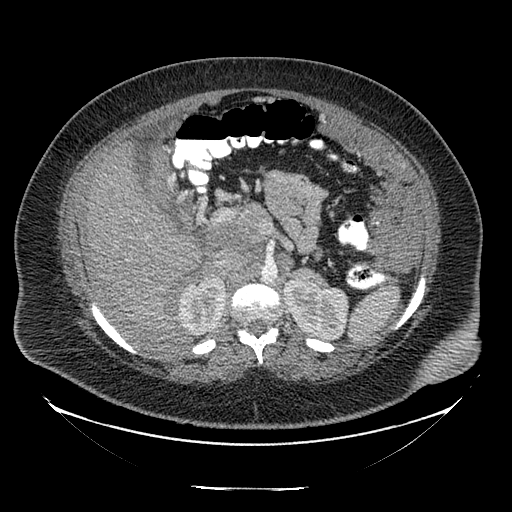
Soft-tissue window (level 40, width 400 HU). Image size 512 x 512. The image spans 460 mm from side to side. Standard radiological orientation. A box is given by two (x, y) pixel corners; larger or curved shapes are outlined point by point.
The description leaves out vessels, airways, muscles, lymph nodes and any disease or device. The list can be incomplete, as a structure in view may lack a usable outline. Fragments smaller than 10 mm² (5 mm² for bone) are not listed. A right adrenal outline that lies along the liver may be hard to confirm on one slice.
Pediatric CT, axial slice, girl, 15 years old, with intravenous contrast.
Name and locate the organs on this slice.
The liver is at outline (134, 140) (137, 141) (132, 168) (134, 186) (179, 228) (194, 236) (200, 245) (198, 265) (174, 283) (168, 296) (170, 319) (180, 340) (151, 335) (129, 320) (102, 291) (87, 251) (85, 210) (93, 173) (107, 151); 106.0 cm². Large intestine at outline (285, 97) (305, 104) (315, 116) (318, 135) (359, 163) (361, 172) (357, 179) (306, 143) (301, 146) (287, 143) (279, 147) (274, 144) (267, 146) (263, 141) (257, 149) (242, 146) (214, 161) (203, 197) (197, 196) (186, 178) (179, 177) (170, 154) (174, 131) (187, 114) (202, 112) (216, 116) (231, 106) (243, 106) (247, 102) (266, 104); (336, 210)-(370, 252); outline (361, 259) (366, 260) (370, 266) (375, 270) (394, 275) (397, 277) (398, 283) (396, 284) (391, 282) (384, 282) (365, 291) (349, 286) (345, 282) (345, 274) (355, 262); 83.3 cm². Right kidney: (178, 275)-(225, 335); 18.0 cm². Duodenum: outline (241, 199) (244, 202) (236, 211) (234, 223) (235, 234) (241, 241) (248, 244) (265, 243) (264, 248) (254, 258) (244, 257) (239, 252) (231, 248) (223, 248) (217, 253) (209, 252) (203, 243) (203, 231) (207, 222) (216, 212) (222, 208) (237, 203); 13.8 cm². Pancreas at (236, 203)-(272, 242); outline (305, 267) (310, 267) (315, 270) (327, 281) (329, 285) (321, 286) (310, 279) (301, 277) (289, 277) (283, 280) (281, 279) (281, 276) (283, 274); 11.5 cm². Small intestine: outline (260, 165) (268, 169) (277, 168) (304, 174) (329, 192) (329, 195) (322, 200) (320, 212) (322, 225) (318, 244) (324, 247) (324, 254) (319, 261) (315, 261) (312, 254) (300, 254) (297, 251) (295, 243) (266, 204) (262, 177) (257, 173) (241, 172) (246, 167) (256, 168); 32.4 cm². The spinal canal is at (249, 318)-(266, 335). Left kidney at outline (291, 279) (310, 282) (319, 288) (336, 288) (346, 295) (347, 314) (341, 335) (333, 339) (323, 339) (306, 332) (298, 325) (284, 297) (284, 285); 23.3 cm². Spleen at outline (387, 285) (397, 288) (400, 292) (398, 302) (388, 320) (376, 333) (355, 342) (351, 341) (348, 338) (347, 331) (349, 319) (353, 310) (368, 294); 15.0 cm². Bones at outline (93, 305) (99, 310) (108, 323) (132, 348) (134, 352) (129, 351) (117, 343) (102, 328) (93, 314); (192, 339)-(215, 354); (232, 284)-(279, 309); outline (271, 328) (275, 328) (278, 331) (275, 337) (276, 340) (274, 342) (267, 343) (262, 348) (261, 363) (254, 349) (250, 345) (243, 343) (240, 340) (240, 336) (238, 333) (240, 330) (244, 330) (250, 335) (259, 338); (306, 338)-(334, 351); outline (422, 278) (424, 279) (424, 291) (420, 302) (412, 314) (398, 326) (397, 323) (406, 311). Skin surface at outline (224, 56) (302, 58) (351, 70) (403, 97) (438, 131) (472, 186) (482, 222) (479, 273) (481, 346) (475, 362) (467, 371) (447, 381) (423, 387) (390, 407) (342, 423) (301, 429) (211, 429) (153, 419) (112, 405) (35, 365) (21, 352) (13, 332) (19, 292) (15, 223) (29, 180) (52, 140) (86, 103) (124, 80) (176, 62).